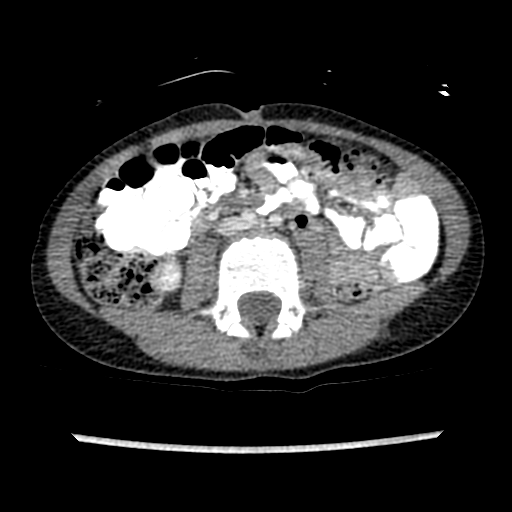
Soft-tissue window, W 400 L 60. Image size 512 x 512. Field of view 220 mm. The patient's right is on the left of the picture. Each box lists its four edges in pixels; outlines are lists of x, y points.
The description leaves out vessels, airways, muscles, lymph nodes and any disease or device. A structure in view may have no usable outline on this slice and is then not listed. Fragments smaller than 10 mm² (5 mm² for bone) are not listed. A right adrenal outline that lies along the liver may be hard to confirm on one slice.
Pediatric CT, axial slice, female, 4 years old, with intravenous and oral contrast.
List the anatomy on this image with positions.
| Organ or tissue | Where |
|---|---|
| Large intestine | outline (88, 214) (94, 215) (95, 227) (101, 231) (111, 248) (123, 250) (140, 246) (155, 256) (157, 261) (151, 269) (149, 280) (152, 287) (163, 294) (158, 308) (146, 311) (111, 308) (93, 302) (85, 294) (74, 274) (71, 244) (79, 219); left=289, top=212, right=311, bottom=232; outline (313, 136) (348, 140) (385, 154) (396, 166) (392, 192) (387, 196) (366, 195) (308, 180) (296, 167) (295, 157) (302, 142); left=339, top=280, right=386, bottom=302 |
| Small intestine | outline (260, 122) (286, 123) (302, 130) (305, 135) (293, 154) (293, 166) (305, 178) (327, 188) (384, 198) (394, 189) (400, 173) (409, 175) (424, 192) (438, 220) (438, 247) (431, 267) (411, 281) (388, 285) (379, 277) (381, 259) (378, 256) (353, 249) (326, 218) (304, 210) (261, 212) (255, 207) (245, 206) (234, 213) (218, 214) (204, 233) (189, 240) (183, 251) (172, 250) (165, 257) (137, 243) (115, 247) (107, 241) (96, 223) (98, 193) (108, 176) (124, 161) (167, 140) (236, 124) |
| Right kidney | left=151, top=256, right=182, bottom=292 |
| Bones | outline (256, 237) (270, 241) (274, 238) (282, 240) (294, 256) (299, 282) (297, 292) (304, 312) (301, 325) (289, 336) (272, 336) (279, 323) (277, 318) (282, 301) (271, 291) (247, 291) (238, 298) (239, 323) (247, 331) (247, 337) (228, 335) (218, 328) (211, 313) (203, 313) (211, 309) (218, 299) (220, 263) (224, 252) (235, 241) |
| Skin surface | outline (277, 103) (319, 105) (375, 125) (426, 150) (462, 181) (479, 213) (484, 259) (476, 291) (456, 322) (431, 342) (399, 357) (295, 380) (214, 382) (132, 373) (97, 363) (60, 339) (36, 304) (31, 262) (44, 215) (68, 180) (118, 140) (185, 108) (224, 104) (252, 110) |